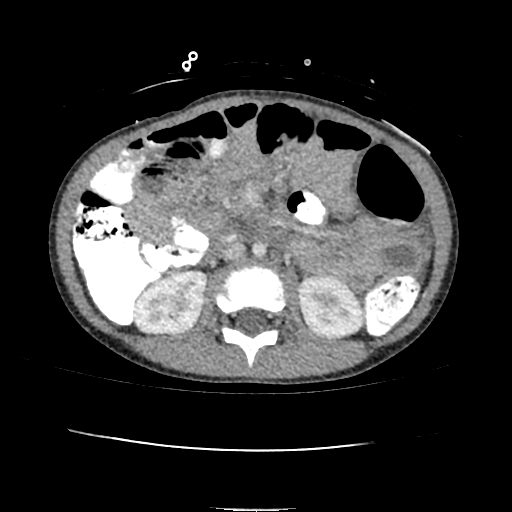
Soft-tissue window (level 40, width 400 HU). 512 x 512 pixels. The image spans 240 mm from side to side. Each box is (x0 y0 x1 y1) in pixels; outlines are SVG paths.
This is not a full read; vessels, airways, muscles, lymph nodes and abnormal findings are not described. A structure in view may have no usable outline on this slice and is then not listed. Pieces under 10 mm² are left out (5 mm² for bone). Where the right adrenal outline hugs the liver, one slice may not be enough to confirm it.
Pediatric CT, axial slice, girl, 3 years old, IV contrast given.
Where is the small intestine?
Outline M258 99L288 102L314 116L354 124L371 135L372 141L357 158L351 192L373 219L398 228L420 229L423 253L417 273L401 271L378 275L366 289L357 292L335 276L304 269L287 249L256 239H242L235 234L227 235L218 252L197 266L165 272L148 262L141 252L140 236L129 212L97 191L89 183L90 179L122 146L139 136L215 108Z with a hole M296 187L310 189L323 199L329 211V221L325 226L302 225L285 212L283 199Z; about 81.4 cm² on this slice.
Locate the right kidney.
Outline M185 271H199L206 276L201 310L193 326L179 333H149L140 330L133 318L134 306L140 295L156 281Z; about 7.9 cm² on this slice.
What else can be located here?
- Spinal canal: outline M249 309L259 310L263 313L266 319V324L262 332L254 336L243 335L239 332L235 324L236 317L238 314Z
- Large intestine: outline M87 188L127 212L142 258L160 274L136 297L131 320L126 325L111 320L97 306L73 252L74 215L78 199Z; outline M295 189L307 190L317 196L323 202L327 211V220L324 224L308 225L297 220L289 214L285 207V201L288 195Z; outline M376 143L391 146L410 166L423 186L426 196L425 207L411 225H396L376 218L361 204L355 194L354 183L360 158L368 147Z; outline M396 274H409L417 280L419 292L415 302L411 309L387 332L379 336L370 335L365 325V296L379 280Z; about 33.2 cm² on this slice
- Left kidney: outline M314 275L328 276L338 280L356 297L363 311V323L355 332L344 337L330 339L320 337L308 328L302 316L298 288L304 279Z; about 7.1 cm² on this slice
- Skeleton: outline M253 267L270 270L276 275L281 283L283 307L278 311H271L262 307L248 305L234 311H223L218 305L217 296H227L228 290L225 284L228 278L233 272Z; outline M224 328L237 330L251 338L263 332L272 330H274L277 333V336L274 343L260 347L255 353L252 362L249 363L245 352L239 345L235 343H229L225 340L223 334Z
- Outer skin contour: outline M240 90L310 95L388 123L426 149L449 188L457 217L458 247L447 294L433 319L410 344L361 374L305 385L211 384L177 379L142 367L102 344L78 323L60 295L50 263L49 224L58 190L78 158L97 141L117 130L177 112L217 93Z